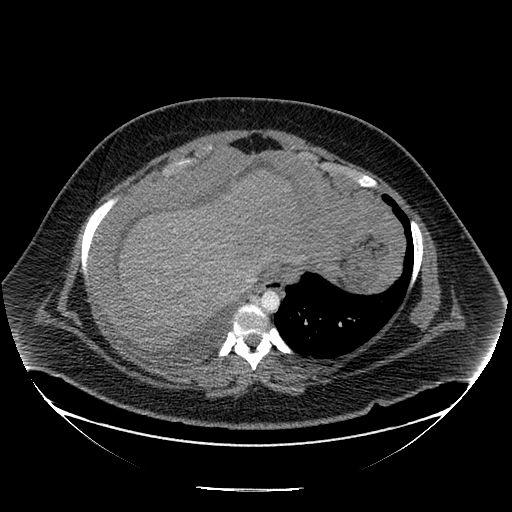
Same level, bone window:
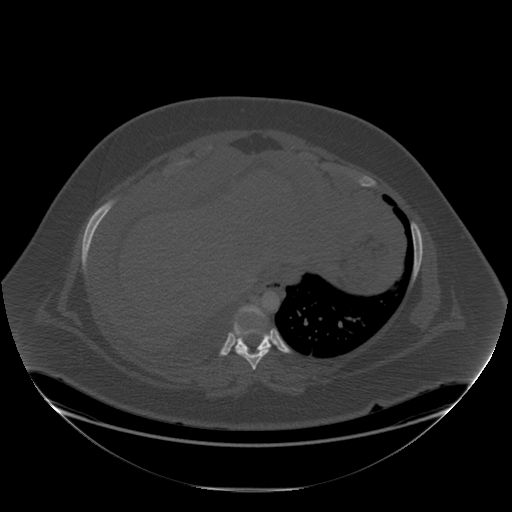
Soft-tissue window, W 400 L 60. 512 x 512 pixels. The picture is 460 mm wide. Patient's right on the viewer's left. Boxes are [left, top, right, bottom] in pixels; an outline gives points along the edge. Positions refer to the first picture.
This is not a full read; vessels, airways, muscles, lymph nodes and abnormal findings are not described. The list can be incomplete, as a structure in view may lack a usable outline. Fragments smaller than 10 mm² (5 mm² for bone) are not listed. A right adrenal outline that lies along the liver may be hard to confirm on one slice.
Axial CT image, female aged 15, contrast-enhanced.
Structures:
| Label | Position |
|---|---|
| Liver | outline 255,168 269,168 280,173 294,188 299,229 292,256 261,272 248,288 193,329 172,333 143,319 130,304 118,280 120,252 131,228 149,214 203,206 |
| Spinal canal | [245, 333, 260, 346] |
| Left lung | outline 385,197 395,203 409,223 412,265 402,300 389,319 351,351 333,357 299,353 284,340 275,324 275,315 287,296 288,286 297,284 307,273 317,274 347,294 375,296 392,289 401,278 405,270 408,238 403,223 with a hole 349,315 360,319 355,322 347,320 with a hole 339,319 343,323 341,328 338,327 |
| Skeleton | outline 111,200 113,200 111,207 100,221 94,232 88,249 86,264 83,266 82,237 86,225 95,211; outline 235,322 243,330 252,329 259,332 258,333 253,331 242,335 242,339 248,347 249,353 255,353 258,350 257,346 262,339 263,333 268,333 273,328 276,330 278,335 290,351 281,351 271,341 269,351 262,357 256,365 255,369 252,368 249,362 244,357 235,351 235,347 233,345 226,355 221,355 220,351 228,336 228,333 234,331; outline 250,305 259,308 264,315 257,315 253,311 249,313 247,311 239,311 244,306; [359, 176, 375, 186]; outline 413,222 417,225 422,237 422,260 416,276 413,280 415,263 415,246 413,241 413,232 411,228 411,224 |
| Outer skin contour | outline 218,96 279,98 333,108 379,128 415,158 477,244 506,296 504,317 492,355 473,383 466,386 441,385 394,405 375,407 364,415 345,421 297,429 239,431 192,427 130,413 59,379 31,371 25,365 9,323 2,281 25,250 63,186 89,153 126,122 176,102 |